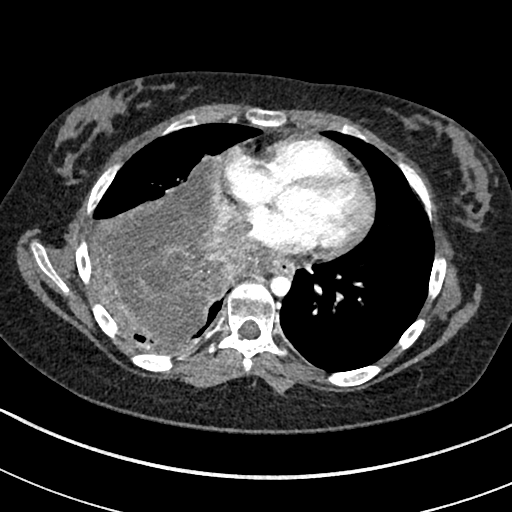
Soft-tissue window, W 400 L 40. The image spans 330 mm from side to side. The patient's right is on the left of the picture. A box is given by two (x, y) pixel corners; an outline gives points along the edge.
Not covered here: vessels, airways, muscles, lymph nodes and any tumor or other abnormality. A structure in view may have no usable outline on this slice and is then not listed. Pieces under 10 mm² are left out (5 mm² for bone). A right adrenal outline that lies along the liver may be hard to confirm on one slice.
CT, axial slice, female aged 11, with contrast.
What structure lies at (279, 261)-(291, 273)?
Esophagus.
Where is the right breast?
Outline (162, 75) (196, 78) (218, 87) (223, 93) (211, 102) (173, 113) (122, 143) (86, 187) (68, 191) (55, 183) (44, 165) (46, 142) (55, 123) (72, 107) (102, 90).
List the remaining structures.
Right lung: outline (205, 124) (237, 124) (254, 128) (258, 133) (218, 153) (205, 153) (184, 177) (177, 177) (176, 183) (158, 197) (146, 199) (109, 217) (95, 215) (116, 175) (135, 154) (159, 138); (211, 303)-(219, 315)
Heart: outline (277, 131) (306, 132) (331, 140) (348, 150) (369, 176) (375, 198) (371, 225) (360, 241) (336, 257) (324, 261) (301, 260) (252, 242) (246, 236) (247, 221) (222, 187) (219, 163) (224, 152) (256, 136)
Spinal canal: (241, 321)-(258, 337)
Left lung: outline (329, 132) (351, 136) (373, 146) (400, 170) (427, 217) (433, 239) (427, 294) (417, 316) (380, 358) (345, 371) (328, 371) (311, 363) (288, 339) (280, 324) (282, 301) (296, 272) (303, 269) (312, 274) (315, 265) (346, 254) (366, 237) (374, 223) (376, 194) (372, 180) (362, 162) (329, 137) with a hole (315, 283) (322, 288) (320, 295) (313, 289) with a hole (337, 291) (342, 294) (343, 299) (336, 303) (335, 293)
Left breast: outline (389, 102) (416, 104) (451, 119) (474, 136) (494, 158) (507, 182) (509, 201) (503, 225) (490, 243) (474, 246) (452, 235) (425, 171) (371, 125) (371, 111)
Skeleton: outline (35, 244) (39, 244) (43, 248) (47, 260) (53, 267) (55, 274) (61, 279) (68, 289) (66, 292) (59, 285) (54, 283) (52, 280) (53, 279) (39, 265) (34, 254) (34, 250) (32, 248); (76, 243)-(90, 282); outline (115, 166) (117, 166) (117, 168) (115, 170) (113, 178) (97, 201) (97, 203) (88, 211) (88, 201) (92, 189) (105, 172) (110, 167); outline (98, 304) (109, 314) (116, 324) (117, 329) (112, 337) (108, 335) (100, 327) (95, 318) (93, 308); (133, 354)-(171, 371); outline (190, 114) (197, 122) (196, 124) (180, 127) (178, 129) (172, 129) (165, 133) (164, 132) (172, 124) (182, 117); (206, 344)-(215, 353); (207, 318)-(222, 336); outline (242, 284) (260, 284) (271, 296) (275, 311) (271, 339) (275, 346) (283, 352) (272, 353) (265, 350) (257, 352) (249, 358) (251, 365) (248, 369) (243, 363) (245, 356) (241, 352) (232, 347) (219, 347) (224, 338) (232, 333) (228, 322) (228, 299) (232, 292) with a hole (247, 319) (254, 320) (260, 328) (261, 333) (254, 340) (239, 339) (237, 330); (246, 108)-(284, 125); outline (367, 366) (375, 366) (379, 370) (369, 379) (357, 385) (338, 385) (329, 380) (336, 373) (356, 370); (342, 126)-(364, 138); outline (400, 164) (411, 169) (412, 172) (420, 179) (425, 188) (430, 203) (430, 216) (425, 203) (409, 182); outline (418, 320) (422, 320) (424, 322) (421, 331) (409, 346) (403, 348) (400, 343) (402, 335) (412, 324); (429, 259)-(445, 296)
Outer skin contour: outline (194, 70) (266, 74) (377, 90) (444, 114) (489, 150) (511, 185) (511, 325) (483, 373) (461, 396) (417, 415) (353, 429) (292, 435) (205, 431) (134, 417) (86, 401) (44, 375) (1, 340) (0, 201) (39, 138) (66, 109) (98, 90) (149, 74)